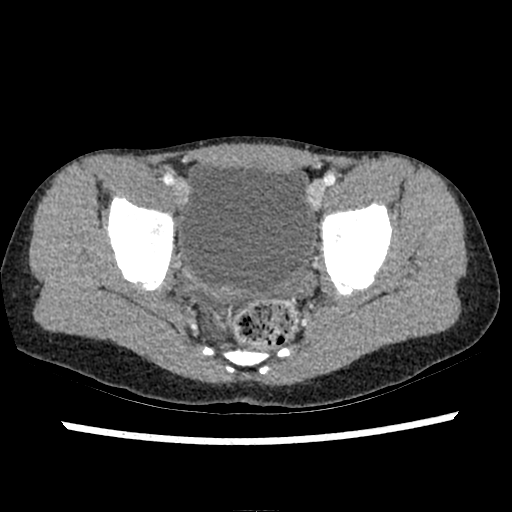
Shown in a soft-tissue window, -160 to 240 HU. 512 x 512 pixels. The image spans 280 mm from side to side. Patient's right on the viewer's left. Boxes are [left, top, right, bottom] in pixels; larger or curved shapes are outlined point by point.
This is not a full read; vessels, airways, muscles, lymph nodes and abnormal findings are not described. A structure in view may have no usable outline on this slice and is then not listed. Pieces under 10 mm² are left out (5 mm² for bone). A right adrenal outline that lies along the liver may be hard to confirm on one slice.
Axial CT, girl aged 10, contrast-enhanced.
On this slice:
Urinary bladder: outline 200,161 236,167 293,168 305,173 308,177 307,204 315,220 317,239 310,260 294,278 273,290 256,293 213,287 199,280 187,267 178,252 178,231 189,192 188,170
Rectum: outline 263,298 290,302 300,314 300,326 296,336 277,349 262,350 243,345 234,338 232,333 231,324 234,315 244,306
Uterus and cervix: outline 212,288 219,290 234,290 249,294 257,294 259,297 248,302 223,304 219,303 212,297 210,292 210,289
Gonads (ovaries): outline 183,268 187,269 199,282 205,285 209,289 209,293 206,293 198,289 184,289 180,284 180,274; outline 307,270 313,272 317,276 317,285 309,295 303,298 291,298 277,295 274,293 274,291 284,287
Bones: outline 115,197 125,198 139,208 167,214 171,218 173,232 170,260 164,278 154,289 146,289 140,281 129,281 117,265 107,230 110,208; outline 235,351 265,353 267,354 267,356 257,363 250,365 242,365 235,363 225,356 226,353; [278, 348, 289, 356]; outline 373,203 385,207 391,227 385,257 367,287 353,289 348,294 340,293 326,269 322,223 331,214 366,208
Skin surface: outline 227,136 264,136 338,150 395,152 415,158 444,175 473,210 496,269 499,302 486,331 464,352 406,381 358,398 308,408 166,403 109,387 25,353 14,337 1,298 0,265 1,255 35,190 60,167 93,151 162,148